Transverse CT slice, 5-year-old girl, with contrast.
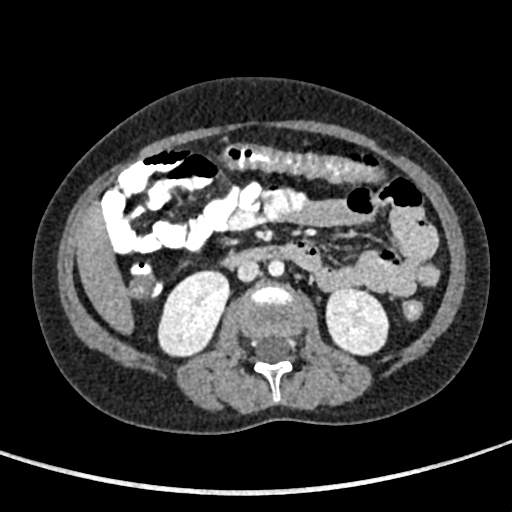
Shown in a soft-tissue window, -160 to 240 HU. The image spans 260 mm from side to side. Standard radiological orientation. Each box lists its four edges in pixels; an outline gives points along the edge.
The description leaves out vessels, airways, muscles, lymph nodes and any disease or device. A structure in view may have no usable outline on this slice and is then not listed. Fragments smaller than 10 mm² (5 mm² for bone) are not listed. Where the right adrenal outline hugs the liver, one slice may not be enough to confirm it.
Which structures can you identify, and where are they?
[{"structure": "liver", "location": ["outline (94, 202) (101, 208) (104, 226) (131, 308) (133, 328) (127, 335) (116, 331) (101, 317) (86, 293) (78, 270) (76, 253) (78, 230) (85, 211)"], "area": "10.9 cm²"},
{"structure": "small intestine", "location": ["outline (172, 148) (205, 154) (219, 164) (220, 171) (206, 185) (168, 201) (156, 211) (138, 216) (131, 227) (140, 234) (150, 232) (158, 219) (183, 222) (215, 198) (225, 196) (234, 184) (240, 188) (254, 180) (263, 187) (284, 184) (298, 192) (304, 190) (313, 202) (345, 198) (359, 184) (367, 185) (376, 192) (395, 176) (403, 175) (423, 194) (425, 214) (437, 230) (439, 243) (431, 262) (439, 270) (439, 277) (433, 286) (425, 287) (418, 283) (413, 294) (403, 297) (370, 291) (363, 285) (327, 292) (320, 288) (312, 274) (318, 271) (319, 265) (287, 244) (295, 239) (309, 240) (319, 249) (323, 263) (332, 268) (352, 264) (366, 249) (397, 248) (389, 222) (389, 202) (377, 209) (373, 219) (362, 223) (320, 227) (264, 222) (248, 229) (214, 230) (199, 253) (185, 246) (168, 248) (164, 245) (143, 253) (116, 251) (102, 208) (106, 191) (128, 167) (148, 155)"], "area": "56.6 cm²"},
{"structure": "large intestine", "location": ["left=127, top=259, right=163, bottom=300", "outline (238, 142) (289, 153) (340, 156) (371, 169) (384, 166) (389, 171) (389, 176) (380, 182) (336, 184) (324, 178) (306, 179) (302, 175) (292, 176) (286, 172) (267, 173) (258, 168) (237, 173) (224, 167) (219, 156) (226, 146)", "left=401, top=299, right=423, bottom=321"], "area": "14.2 cm²"},
{"structure": "right kidney", "location": ["outline (203, 271) (217, 272) (226, 278) (228, 294) (223, 310) (210, 339) (202, 349) (189, 356) (171, 355) (162, 348) (159, 341) (159, 324) (164, 304) (184, 279)"], "area": "11.2 cm²"},
{"structure": "duodenum", "location": ["outline (274, 245) (286, 246) (303, 255) (311, 260) (317, 266) (317, 269) (306, 269) (295, 261) (288, 258) (267, 258) (257, 261) (243, 258) (239, 265) (234, 266) (232, 270) (230, 270) (221, 263) (221, 260) (223, 258) (231, 254) (249, 248)"], "area": "3.1 cm²"},
{"structure": "left kidney", "location": ["outline (342, 289) (359, 290) (371, 295) (385, 312) (388, 321) (385, 341) (371, 353) (356, 354) (346, 351) (331, 336) (326, 319) (327, 302) (335, 292)"], "area": "8.4 cm²"},
{"structure": "bones", "location": ["left=252, top=287, right=290, bottom=302", "outline (283, 361) (289, 362) (291, 365) (291, 369) (289, 371) (284, 372) (279, 377) (279, 382) (277, 385) (279, 391) (279, 398) (275, 400) (274, 391) (270, 381) (265, 375) (256, 371) (254, 367) (258, 362) (276, 364)"]},
{"structure": "skin surface", "location": ["outline (239, 76) (270, 76) (311, 82) (379, 108) (426, 141) (448, 163) (469, 192) (483, 222) (489, 251) (489, 292) (485, 316) (475, 345) (463, 366) (446, 386) (429, 399) (397, 415) (365, 425) (276, 421) (210, 437) (168, 435) (132, 427) (105, 414) (82, 397) (56, 365) (40, 328) (32, 291) (34, 241) (55, 191) (96, 142) (139, 109) (193, 84)"]}]